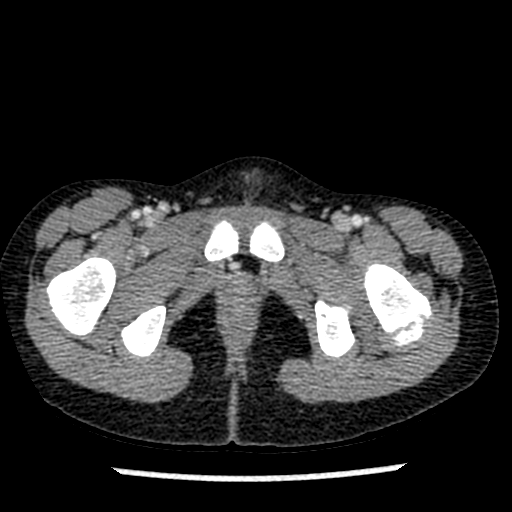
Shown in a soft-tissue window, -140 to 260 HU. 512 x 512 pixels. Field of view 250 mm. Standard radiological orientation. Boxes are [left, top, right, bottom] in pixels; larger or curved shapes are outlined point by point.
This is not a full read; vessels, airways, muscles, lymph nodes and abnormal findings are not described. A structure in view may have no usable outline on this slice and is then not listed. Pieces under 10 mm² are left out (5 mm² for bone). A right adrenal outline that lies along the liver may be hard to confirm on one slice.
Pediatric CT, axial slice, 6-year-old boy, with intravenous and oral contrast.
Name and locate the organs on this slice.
The right proximal femur is at outline 94,258 101,258 111,263 114,271 113,286 108,302 99,311 89,328 78,332 69,329 61,320 49,298 48,288 60,274. Left proximal femur at outline 380,262 399,273 424,298 427,304 428,314 425,327 410,344 402,348 393,345 390,335 370,304 364,288 362,278 366,269 372,264. The other bones are at [121, 306, 166, 356]; [204, 221, 238, 260]; [250, 222, 284, 261]; [315, 301, 354, 357]. The skin surface is at outline 246,156 279,161 334,190 420,202 460,222 474,237 488,262 498,302 495,344 475,381 443,403 396,425 345,441 304,447 191,446 139,441 86,425 49,403 24,363 1,300 1,248 21,220 42,198 73,182 114,178 172,183 222,162.